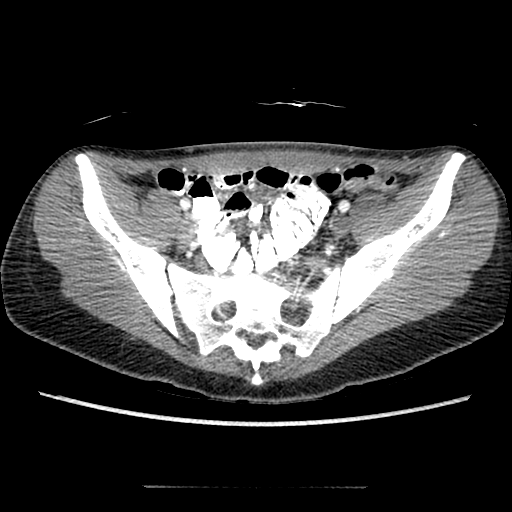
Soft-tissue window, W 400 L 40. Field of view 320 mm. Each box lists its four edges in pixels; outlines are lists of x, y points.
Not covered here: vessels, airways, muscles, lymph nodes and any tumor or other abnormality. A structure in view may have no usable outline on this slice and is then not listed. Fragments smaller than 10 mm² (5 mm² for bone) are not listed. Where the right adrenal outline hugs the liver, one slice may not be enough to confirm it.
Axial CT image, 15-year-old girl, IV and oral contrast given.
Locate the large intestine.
At left=314, top=163, right=397, bottom=195.
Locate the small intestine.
Outline (265, 164) (311, 175) (317, 191) (331, 200) (331, 204) (314, 235) (295, 254) (263, 270) (230, 273) (214, 269) (201, 249) (197, 236) (199, 225) (191, 208) (192, 199) (160, 190) (156, 185) (157, 172) (163, 166) (172, 166) (199, 174) (231, 174).
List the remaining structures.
- Skeleton: outline (80, 154) (89, 159) (111, 215) (131, 239) (154, 249) (168, 264) (196, 274) (220, 272) (232, 276) (261, 272) (267, 280) (290, 293) (281, 303) (279, 314) (287, 325) (295, 327) (300, 327) (308, 319) (312, 310) (310, 297) (326, 279) (327, 270) (340, 268) (367, 243) (403, 227) (422, 208) (450, 158) (460, 154) (463, 160) (453, 180) (445, 215) (402, 255) (392, 275) (356, 308) (332, 324) (308, 355) (301, 356) (293, 344) (284, 343) (276, 360) (263, 361) (255, 368) (225, 344) (203, 353) (173, 296) (170, 300) (176, 332) (170, 331) (159, 320) (119, 263) (117, 250) (85, 214) (84, 192) (76, 162) with a hole (227, 300) (236, 304) (236, 313) (231, 319) (217, 323) (211, 312) with a hole (239, 328) (257, 333) (271, 331) (277, 338) (253, 349) (236, 335); left=253, top=375, right=260, bottom=383
- Outer skin contour: outline (270, 140) (392, 150) (452, 145) (474, 154) (497, 182) (510, 214) (510, 297) (498, 326) (482, 339) (402, 375) (350, 387) (311, 401) (266, 404) (219, 401) (169, 385) (135, 379) (40, 341) (11, 320) (1, 298) (1, 250) (28, 194) (63, 154) (87, 145) (154, 150)